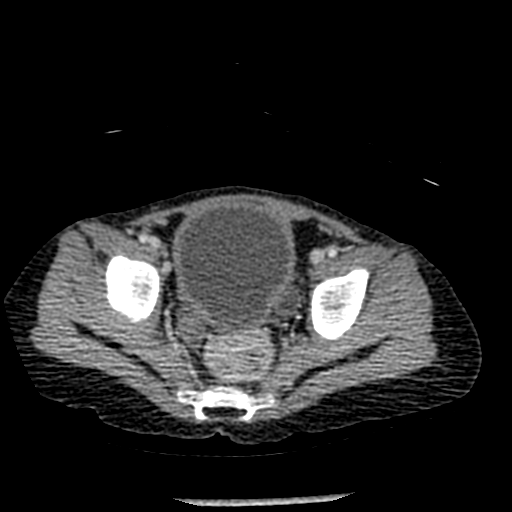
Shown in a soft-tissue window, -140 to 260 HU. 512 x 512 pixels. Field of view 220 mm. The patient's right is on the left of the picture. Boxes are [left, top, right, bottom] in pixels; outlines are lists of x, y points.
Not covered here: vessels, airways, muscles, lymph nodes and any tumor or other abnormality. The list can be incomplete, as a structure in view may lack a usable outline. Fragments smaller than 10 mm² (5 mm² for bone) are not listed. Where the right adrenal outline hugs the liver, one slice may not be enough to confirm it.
CT, axial slice, boy aged 2, IV and oral contrast given.
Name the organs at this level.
Urinary bladder and rectum.
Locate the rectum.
Outline 263,328 267,328 269,332 274,349 274,358 269,372 262,379 251,383 225,382 217,379 208,371 203,361 203,349 210,336 247,336.
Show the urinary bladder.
Outline 227,200 250,200 274,210 289,227 295,250 295,270 290,282 264,325 247,334 225,333 203,319 180,289 171,261 172,237 180,222 198,208.
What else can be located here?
Skeleton: outline 119,255 130,260 149,264 155,269 159,278 159,289 153,309 149,315 137,321 132,321 125,314 114,309 106,296 108,293 106,283 107,267 112,258; outline 218,387 231,388 247,395 250,398 256,398 258,400 270,397 273,399 274,405 272,407 259,407 247,420 242,418 247,413 245,408 239,408 234,405 204,405 201,408 201,412 205,417 203,419 199,419 196,417 194,411 195,407 191,403 183,403 178,399 178,392 193,391 200,394 208,390 213,391; outline 355,269 364,269 368,273 359,311 353,323 340,336 335,339 323,337 315,330 312,321 311,303 314,290 326,280 345,276
Outer skin contour: outline 217,186 248,186 310,198 420,252 447,279 477,333 480,365 469,389 445,405 418,413 261,445 244,445 220,438 177,439 133,433 43,393 24,363 5,308 10,287 33,255 55,234 77,221